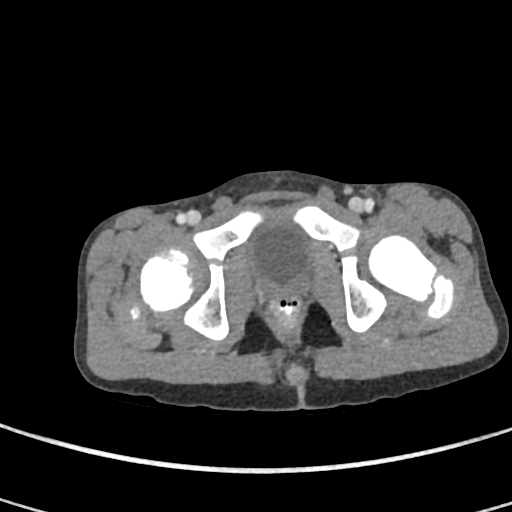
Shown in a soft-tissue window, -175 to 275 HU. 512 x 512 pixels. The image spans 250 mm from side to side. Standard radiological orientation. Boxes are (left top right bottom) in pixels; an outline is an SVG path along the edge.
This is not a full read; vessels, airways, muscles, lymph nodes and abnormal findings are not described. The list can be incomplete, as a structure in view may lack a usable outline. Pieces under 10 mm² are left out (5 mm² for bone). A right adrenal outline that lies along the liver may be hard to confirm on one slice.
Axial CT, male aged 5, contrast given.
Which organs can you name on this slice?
Bladder, rectum, upper right femur and upper left femur.
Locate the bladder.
Outline M276 216L292 220L310 239L317 265L313 281L291 289H277L255 273L249 253L252 234L263 222Z.
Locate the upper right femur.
Outline M164 248H175L187 255L189 269L193 277L191 297L181 305L162 311H154L145 305L139 316L133 319L130 309L141 298L140 275L142 268L151 255Z.
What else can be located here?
Rectum: outline M285 294L298 295L302 301V308L299 321L292 333H287L279 328L272 321L268 313L269 301L274 296Z
Upper left femur: outline M387 236H400L412 243L440 274L451 281L452 299L449 311L439 317H432L428 313V309L434 302L431 295L423 300L414 299L391 289L374 276L369 266L370 254L375 245Z
Remaining bones: outline M212 263L222 267L224 282V303L228 332L225 337L220 340L209 338L184 322L186 312L210 286L211 273L209 266Z; outline M247 211L257 213L261 217V220L252 228L247 238L243 242L229 248L224 254L223 259L219 260L217 258H207L196 245L193 239L194 236L199 232L216 228Z; outline M307 206H315L335 220L356 229L359 234L355 244L350 248L340 251L332 241L319 240L312 237L294 219L296 213L300 209Z; outline M348 256H354L356 258L355 265L357 277L379 291L386 302L379 317L362 332L353 330L347 321L342 279V258Z
Body surface (skin): outline M260 170H293L346 183L423 182L453 193L469 209L481 233L493 283L510 314V348L484 371L454 383L361 405L309 411H222L199 406L182 407L106 391L92 384L82 374L74 355L78 264L92 231L107 218L129 208L199 194Z